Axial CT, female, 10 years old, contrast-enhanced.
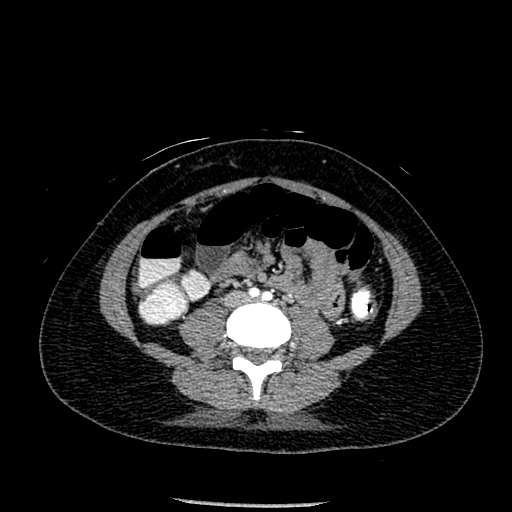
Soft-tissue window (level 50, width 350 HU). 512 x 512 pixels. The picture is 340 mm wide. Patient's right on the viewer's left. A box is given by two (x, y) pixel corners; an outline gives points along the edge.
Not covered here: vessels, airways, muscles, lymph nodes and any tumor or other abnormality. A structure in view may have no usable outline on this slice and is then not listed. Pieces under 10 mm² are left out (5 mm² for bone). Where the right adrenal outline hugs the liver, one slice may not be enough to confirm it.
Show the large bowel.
Outline (162, 224) (170, 225) (182, 242) (182, 270) (185, 272) (192, 267) (202, 272) (209, 279) (210, 289) (201, 299) (192, 302) (181, 318) (155, 327) (145, 323) (138, 313) (130, 276) (145, 234); (350, 282)-(377, 322).
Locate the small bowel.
Outline (262, 182) (272, 182) (348, 210) (372, 233) (375, 251) (361, 279) (351, 279) (344, 287) (346, 304) (337, 319) (326, 319) (319, 309) (304, 307) (288, 292) (264, 285) (256, 278) (231, 275) (213, 286) (209, 276) (196, 262) (196, 234) (209, 208) (228, 194).
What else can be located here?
- Bone: (226, 304)-(291, 348); outline (235, 357) (242, 357) (257, 366) (269, 360) (278, 360) (281, 363) (281, 369) (279, 371) (267, 374) (262, 380) (258, 399) (254, 398) (252, 384) (249, 376) (240, 369) (234, 369) (232, 361)
- Body surface (skin): outline (263, 137) (305, 138) (319, 142) (376, 171) (419, 213) (459, 271) (477, 311) (483, 355) (479, 376) (471, 393) (459, 410) (436, 429) (386, 447) (296, 455) (162, 445) (127, 437) (90, 421) (65, 405) (48, 385) (38, 347) (46, 305) (70, 259) (116, 201) (151, 169) (184, 152) (215, 142)